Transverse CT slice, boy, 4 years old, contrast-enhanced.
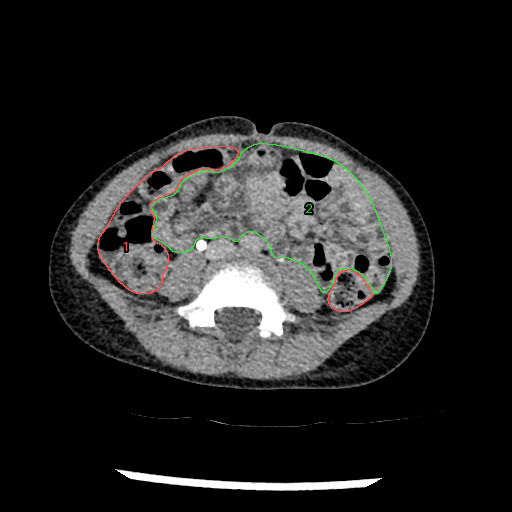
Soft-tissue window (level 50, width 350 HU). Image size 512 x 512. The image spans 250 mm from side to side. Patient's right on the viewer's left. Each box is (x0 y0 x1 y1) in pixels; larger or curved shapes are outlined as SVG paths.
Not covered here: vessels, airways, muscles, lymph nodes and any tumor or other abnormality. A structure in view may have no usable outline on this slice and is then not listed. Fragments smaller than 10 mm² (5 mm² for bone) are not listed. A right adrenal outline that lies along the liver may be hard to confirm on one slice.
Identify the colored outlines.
1: large intestine
2: small intestine
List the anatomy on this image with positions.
Small intestine: outline M257 143L276 144L325 156L341 164L358 180L373 204L391 255V268L379 292H374L366 279L351 268L339 269L329 289L322 292L305 266L287 257L273 256L267 242L253 231L244 233L237 241L228 237H201L184 252L172 251L153 236L156 216L151 205L155 201L172 195L184 179L197 172H218L230 167L244 149Z
Large intestine: outline M209 146H229L238 154L221 169L202 168L187 175L173 192L149 205L154 216L151 236L167 251L168 262L161 285L156 290L150 293L129 290L101 259L97 249L99 236L119 203L147 174L179 152Z; (327 269 372 311)
Bones: outline M227 268L230 271L235 268L246 274L248 272L246 268L254 270V275H258L261 282L273 291L286 316L281 323L282 332L279 335L272 331L267 336L260 334L262 314L253 307L232 305L217 308L213 313L214 324L212 326H192L188 314L179 313L178 310L181 307L192 303L205 286L220 271Z
Skin surface: outline M218 116L243 118L261 127L297 122L323 129L379 164L408 192L421 214L431 244L433 301L421 339L394 370L375 381L347 388L241 389L211 386L109 357L86 344L65 323L50 291L49 257L54 235L68 209L96 178L122 158L184 126Z